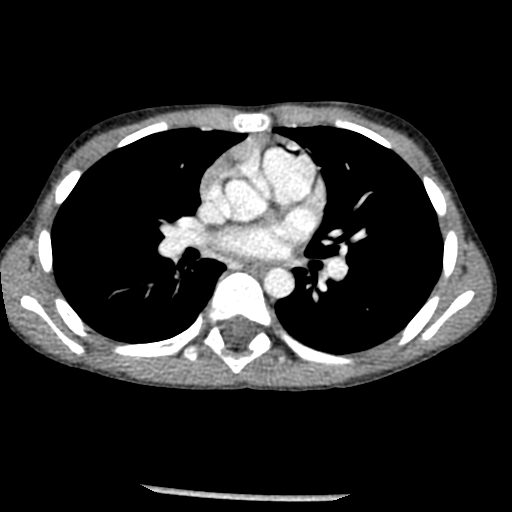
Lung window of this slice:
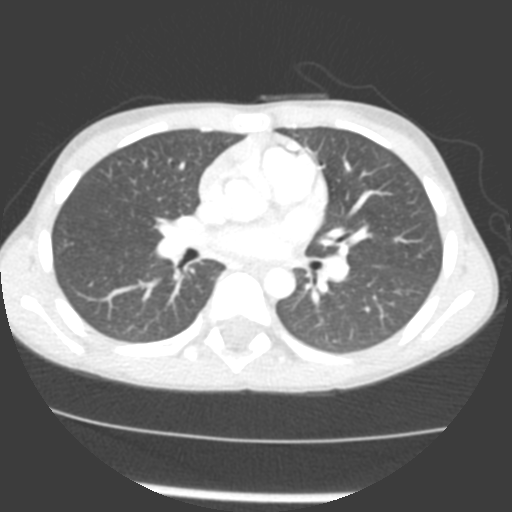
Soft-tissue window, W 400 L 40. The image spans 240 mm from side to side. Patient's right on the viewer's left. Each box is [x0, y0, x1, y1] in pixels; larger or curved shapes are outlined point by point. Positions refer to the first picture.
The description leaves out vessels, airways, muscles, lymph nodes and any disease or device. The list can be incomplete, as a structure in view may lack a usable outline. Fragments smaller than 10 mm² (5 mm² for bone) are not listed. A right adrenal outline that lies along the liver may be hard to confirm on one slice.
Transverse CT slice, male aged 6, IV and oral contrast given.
On this slice:
[{"structure": "right lung", "location": ["outline 180,128 197,128 203,132 221,130 244,137 221,153 203,172 198,188 199,204 193,214 182,215 173,221 159,220 158,228 163,237 156,250 176,265 185,251 192,248 201,258 216,260 225,268 206,304 188,327 157,341 120,341 100,333 85,322 60,289 53,267 52,226 64,201 82,175 96,162 141,138"]},
{"structure": "thymus", "location": ["outline 255,133 270,133 286,139 287,142 280,143 274,141 257,141 240,148 232,154 212,185 207,190 204,190 202,188 201,182 204,174 209,167 225,152"]},
{"structure": "spinal canal", "location": ["[222, 316, 254, 349]"]},
{"structure": "esophagus", "location": ["[242, 259, 265, 276]"]},
{"structure": "left lung", "location": ["outline 313,126 356,132 398,155 421,181 437,217 443,243 441,271 417,312 391,337 367,349 349,353 331,353 303,343 285,329 275,310 276,302 288,296 295,287 294,269 305,268 308,264 305,251 322,222 327,202 320,166 305,148 276,129 with a hole 333,229 340,229 342,233 324,245 321,240 with a hole 343,241 349,244 346,255 348,272 342,280 329,280 327,289 319,292 315,299 312,291 321,260 335,254"]},
{"structure": "skeleton", "location": ["outline 25,295 33,298 40,305 53,324 67,338 79,345 83,351 80,353 76,353 73,351 63,342 52,327 38,313 25,308 21,304 21,299", "[38, 230, 51, 271]", "[55, 171, 79, 203]", "outline 57,299 64,301 77,315 82,324 85,335 80,335 74,332 64,321 56,307", "outline 200,316 201,324 198,332 179,349 170,354 158,356 131,356 124,355 116,351 118,347 122,346 148,344 173,338 187,330", "outline 161,122 164,122 166,124 165,129 154,131 124,145 118,145 125,137 130,134 145,127", "[185, 348, 195, 360]", "[205, 328, 223, 354]", "[210, 273, 270, 324]", "outline 261,333 263,333 269,340 268,348 245,364 238,372 234,372 225,362 223,357 231,357 236,360 242,357 250,356 253,353 253,351 250,349 249,345 252,340", "[233, 114, 268, 131]", "outline 284,335 302,346 316,352 330,356 340,357 349,361 346,363 326,363 306,359 302,357 288,344 284,338", "outline 338,120 342,122 350,122 367,128 384,138 389,142 390,146 385,146 358,131 337,125 336,122", "outline 436,296 438,298 437,305 430,318 411,339 401,344 400,341 403,337 404,331 408,324 418,312 432,298", "outline 469,290 473,292 471,299 463,307 461,307 451,314 431,337 428,339 423,339 422,335 443,315 454,300 464,292", "outline 425,177 429,178 439,188 444,197 446,208 443,214 438,213 428,195 424,184", "[443, 231, 457, 276]"]},
{"structure": "outer skin contour", "location": ["outline 290,101 339,101 378,108 405,120 428,140 455,188 495,276 493,306 486,319 471,334 440,353 386,377 354,386 309,391 176,389 131,383 59,363 39,353 18,336 1,303 1,243 27,216 57,161 80,134 110,117 143,108"]}]